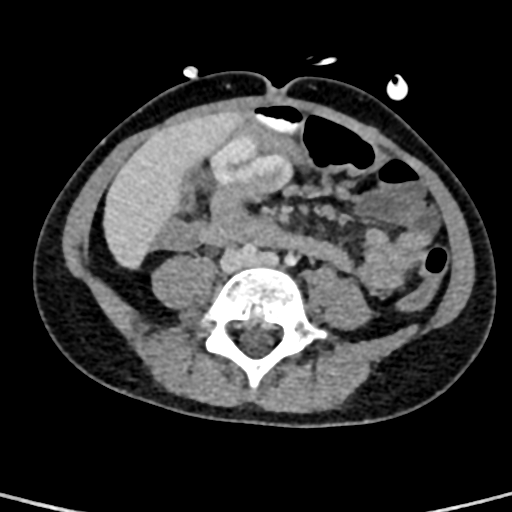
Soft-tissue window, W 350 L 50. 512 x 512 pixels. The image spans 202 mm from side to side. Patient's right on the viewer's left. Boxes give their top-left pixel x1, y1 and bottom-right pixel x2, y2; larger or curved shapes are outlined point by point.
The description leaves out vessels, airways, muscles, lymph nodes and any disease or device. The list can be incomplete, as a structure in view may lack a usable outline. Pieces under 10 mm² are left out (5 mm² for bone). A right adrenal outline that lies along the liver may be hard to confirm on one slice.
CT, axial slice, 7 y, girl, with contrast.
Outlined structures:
| Organ or tissue | Where |
|---|---|
| Liver | outline [221, 112, 242, 114, 244, 118, 207, 156, 182, 171, 178, 203, 153, 235, 138, 264, 135, 267, 122, 265, 110, 249, 104, 228, 106, 197, 114, 179, 133, 154, 154, 135, 181, 122] |
| Gallbladder | x1=183 y1=166 x2=202 y2=186 |
| Small bowel | outline [267, 104, 291, 104, 303, 113, 293, 138, 311, 170, 304, 174, 293, 166, 291, 178, 281, 189, 247, 200, 245, 208, 253, 214, 270, 218, 282, 229, 336, 244, 356, 266, 364, 261, 363, 240, 369, 227, 380, 229, 392, 242, 405, 231, 432, 234, 420, 260, 405, 272, 405, 281, 400, 287, 368, 288, 357, 277, 339, 270, 329, 261, 290, 248, 231, 242, 223, 245, 204, 243, 188, 250, 149, 250, 159, 230, 181, 202, 185, 187, 194, 189, 197, 209, 179, 217, 185, 222, 194, 219, 208, 222, 211, 219, 209, 199, 213, 176, 209, 158, 243, 124, 253, 108] |
| Large bowel | outline [308, 114, 317, 114, 347, 126, 373, 143, 381, 153, 408, 164, 424, 183, 427, 198, 437, 207, 439, 226, 424, 232, 359, 215, 354, 209, 355, 201, 360, 194, 378, 185, 376, 177, 349, 176, 344, 171, 328, 173, 312, 166, 300, 146, 302, 122]; outline [435, 244, 444, 247, 448, 252, 447, 267, 436, 292, 422, 309, 414, 312, 398, 311, 395, 308, 396, 302, 421, 283, 422, 280, 419, 275, 419, 269, 422, 260, 428, 248] |
| Bone | outline [254, 268, 275, 270, 289, 277, 299, 292, 308, 323, 325, 333, 324, 337, 314, 337, 299, 351, 280, 358, 255, 387, 250, 384, 247, 372, 240, 365, 206, 347, 206, 341, 217, 325, 214, 319, 206, 316, 220, 292, 235, 275] with a hole [230, 319, 247, 322, 261, 319, 278, 323, 284, 329, 283, 339, 267, 356, 252, 360, 226, 335, 223, 327] |
| Body surface (skin) | outline [228, 70, 257, 74, 278, 88, 304, 76, 325, 76, 363, 89, 377, 97, 390, 113, 400, 117, 417, 133, 451, 169, 471, 197, 487, 231, 493, 254, 497, 287, 495, 311, 487, 338, 473, 364, 434, 401, 402, 417, 347, 427, 286, 429, 214, 421, 163, 409, 97, 383, 79, 371, 48, 337, 32, 297, 30, 260, 46, 215, 68, 179, 90, 151, 143, 104, 174, 84] |